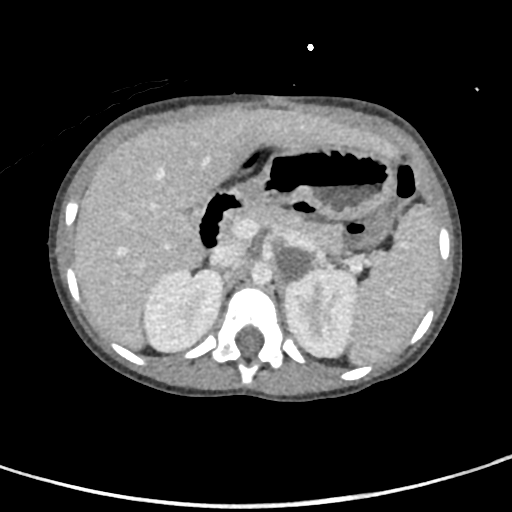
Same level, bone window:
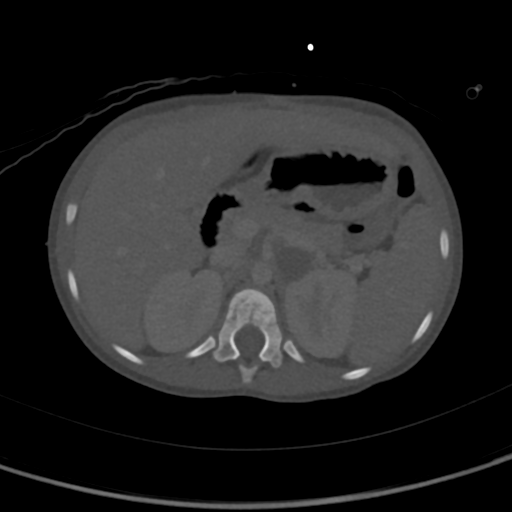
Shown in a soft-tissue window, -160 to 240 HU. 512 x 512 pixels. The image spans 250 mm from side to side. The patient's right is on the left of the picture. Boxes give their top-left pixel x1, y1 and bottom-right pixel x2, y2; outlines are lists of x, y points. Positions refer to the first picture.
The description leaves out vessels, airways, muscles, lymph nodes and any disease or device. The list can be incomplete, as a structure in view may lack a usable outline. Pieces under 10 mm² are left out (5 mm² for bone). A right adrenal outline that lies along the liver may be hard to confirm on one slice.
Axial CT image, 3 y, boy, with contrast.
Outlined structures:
| Label | Position |
|---|---|
| Spinal canal | x1=234 y1=326 x2=264 y2=357 |
| Liver | outline [233, 109, 295, 110, 341, 118, 386, 136, 399, 146, 399, 154, 391, 158, 364, 149, 331, 144, 294, 150, 256, 145, 201, 204, 194, 223, 202, 246, 201, 261, 194, 266, 172, 269, 152, 285, 141, 312, 143, 346, 130, 349, 120, 345, 109, 339, 95, 323, 76, 276, 75, 230, 86, 186, 98, 165, 120, 144, 139, 132, 181, 118] |
| Spleen | outline [415, 204, 429, 207, 437, 222, 440, 274, 435, 295, 416, 330, 399, 350, 375, 364, 353, 365, 347, 352, 359, 285, 389, 251, 398, 225] |
| Stomach | outline [320, 146, 358, 150, 386, 160, 391, 168, 391, 181, 382, 198, 369, 209, 349, 217, 330, 214, 301, 196, 256, 205, 248, 205, 242, 199, 236, 185, 259, 174, 273, 154] |
| Pancreas | outline [264, 204, 298, 216, 333, 234, 343, 243, 342, 252, 338, 256, 330, 255, 311, 239, 276, 222, 257, 220, 247, 217, 240, 219, 237, 218, 237, 213, 240, 209] |
| Duodenum | outline [228, 188, 235, 188, 245, 205, 240, 207, 235, 213, 223, 240, 215, 249, 206, 252, 203, 250, 196, 231, 198, 215, 205, 200, 212, 191] |
| Small intestine | x1=317 y1=222 x2=343 y2=238 |
| Large intestine | outline [258, 147, 267, 148, 266, 153, 260, 161, 248, 172, 242, 175, 235, 174, 235, 170]; outline [402, 150, 407, 151, 417, 169, 420, 181, 419, 193, 396, 213, 389, 235, 373, 249, 348, 248, 341, 221, 310, 220, 271, 203, 303, 198, 330, 216, 341, 219, 357, 217, 376, 206, 385, 197, 393, 180, 391, 160, 398, 159] |
| Right kidney | outline [179, 269, 185, 269, 192, 275, 204, 269, 218, 272, 223, 284, 221, 306, 213, 324, 193, 345, 175, 352, 163, 352, 148, 341, 142, 317, 156, 283] |
| Left kidney | outline [324, 269, 347, 271, 357, 282, 349, 338, 341, 355, 334, 358, 317, 357, 304, 350, 291, 333, 285, 315, 286, 286, 309, 272] |
| Bones | x1=66 y1=204 x2=77 y2=223; x1=68 y1=271 x2=77 y2=297; x1=114 y1=345 x2=141 y2=363; x1=187 y1=336 x2=215 y2=357; outline [245, 288, 259, 290, 270, 299, 274, 306, 276, 322, 281, 333, 279, 345, 281, 361, 278, 366, 263, 361, 259, 357, 265, 337, 257, 326, 250, 323, 242, 326, 235, 333, 234, 343, 239, 352, 236, 358, 219, 361, 214, 356, 214, 352, 218, 348, 217, 336, 226, 317, 229, 303, 237, 292]; x1=240 y1=366 x2=255 y2=382; x1=284 y1=340 x2=302 y2=361; x1=343 y1=367 x2=369 y2=379; x1=413 y1=313 x2=431 y2=340; x1=440 y1=231 x2=449 y2=257 |
| Skin surface | outline [238, 92, 343, 96, 377, 104, 408, 122, 437, 161, 459, 215, 461, 275, 453, 304, 437, 336, 429, 348, 398, 375, 348, 395, 312, 401, 273, 401, 240, 394, 219, 397, 178, 395, 119, 373, 97, 357, 72, 326, 52, 279, 48, 230, 56, 195, 73, 162, 111, 120, 139, 104, 184, 94, 230, 95] |